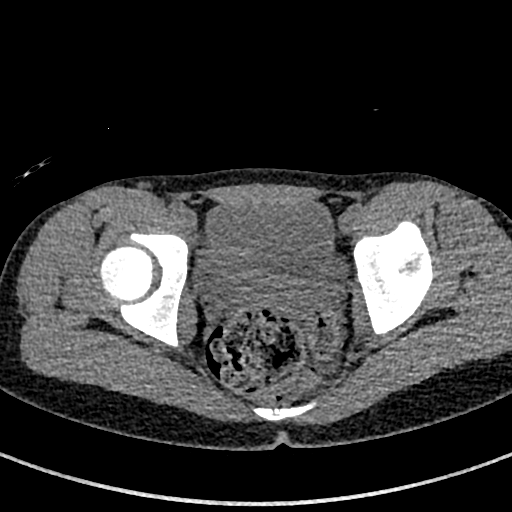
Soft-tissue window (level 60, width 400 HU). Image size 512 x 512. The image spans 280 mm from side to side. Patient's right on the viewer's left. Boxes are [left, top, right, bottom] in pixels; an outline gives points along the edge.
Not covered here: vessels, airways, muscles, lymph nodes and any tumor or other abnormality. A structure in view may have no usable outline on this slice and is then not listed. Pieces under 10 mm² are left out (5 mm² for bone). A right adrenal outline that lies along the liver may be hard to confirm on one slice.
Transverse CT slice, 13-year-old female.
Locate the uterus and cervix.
Outline 224,250 248,251 267,274 316,281 337,280 346,289 347,301 342,308 314,306 299,319 281,305 271,301 252,301 230,308 225,307 223,301 232,284 232,265.
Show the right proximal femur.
Outline 124,246 136,247 146,252 151,257 153,270 153,282 150,289 141,297 129,301 116,300 110,297 104,290 98,275 98,267 105,254 115,248.
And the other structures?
- Gonads (ovaries): outline 207,251 217,251 223,254 229,263 230,268 229,285 222,298 217,302 205,301 199,295 194,284 193,276 196,258 200,253; [332, 255, 349, 279]
- Rectum: outline 253,304 275,306 286,312 299,327 307,355 322,374 319,389 309,399 288,406 261,405 225,386 206,369 202,345 208,324 229,310
- Urinary bladder: outline 296,200 319,202 331,219 334,260 325,277 276,273 264,268 248,247 212,247 204,239 206,212 217,204
- Large intestine: outline 319,308 340,312 343,315 345,326 344,344 341,352 333,359 325,362 316,359 311,354 306,342 304,331 307,316 312,311
- Other bones: outline 134,233 175,235 187,246 186,274 177,306 177,345 166,343 134,327 121,313 122,305 135,304 147,299 159,288 162,280 163,270 158,258 150,249 130,237; outline 309,404 313,404 312,407 300,414 294,416 286,416 279,419 268,419 262,417 254,411 256,408 269,408 273,411 276,408 278,410 282,408 297,408; outline 404,221 411,222 419,230 431,260 432,278 412,314 392,329 376,333 358,279 354,249 364,237 388,234
- Skin surface: outline 236,168 282,168 330,174 424,174 471,192 510,214 510,397 441,423 370,441 319,448 218,451 109,433 63,419 1,393 1,263 19,235 40,213 112,180